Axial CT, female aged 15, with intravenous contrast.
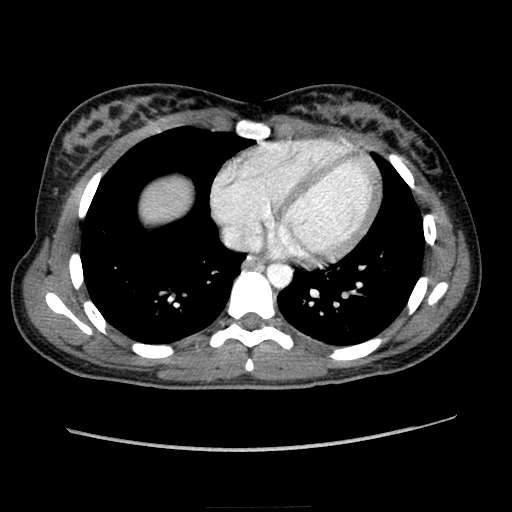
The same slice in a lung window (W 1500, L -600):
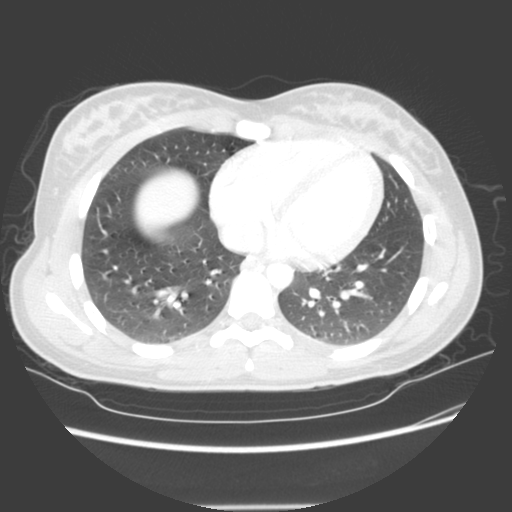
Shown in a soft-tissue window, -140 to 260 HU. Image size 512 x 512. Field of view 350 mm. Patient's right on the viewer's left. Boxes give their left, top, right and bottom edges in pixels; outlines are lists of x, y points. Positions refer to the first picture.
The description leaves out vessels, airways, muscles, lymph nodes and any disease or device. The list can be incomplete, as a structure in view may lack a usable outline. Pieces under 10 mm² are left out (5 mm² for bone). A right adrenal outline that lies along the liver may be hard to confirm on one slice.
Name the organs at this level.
Right breast, right lung, liver, heart, spinal canal, esophagus, left lung and left breast.
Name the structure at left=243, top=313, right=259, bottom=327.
Spinal canal.
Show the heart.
Outline (296, 140) (331, 141) (357, 148) (370, 158) (380, 177) (379, 205) (370, 225) (349, 251) (324, 263) (298, 263) (237, 245) (222, 232) (211, 210) (212, 185) (228, 161) (251, 148); 79.4 cm².
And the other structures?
Right breast: outline (174, 89) (203, 96) (211, 103) (178, 109) (138, 125) (114, 140) (69, 180) (63, 183) (54, 180) (54, 157) (67, 131) (86, 110) (125, 94); 25.1 cm²
Right lung: outline (175, 128) (211, 134) (224, 132) (251, 142) (219, 166) (207, 194) (209, 218) (217, 229) (219, 241) (243, 258) (239, 272) (231, 280) (225, 304) (210, 322) (192, 333) (177, 338) (173, 335) (165, 342) (144, 341) (113, 325) (92, 300) (82, 265) (84, 223) (98, 187) (110, 169) (137, 144) with a hole (165, 169) (180, 169) (194, 178) (198, 186) (198, 203) (187, 218) (167, 228) (157, 238) (148, 236) (139, 228) (133, 207) (141, 185) with a hole (213, 269) (222, 271) (211, 276) (209, 273) with a hole (166, 287) (178, 289) (177, 299) (183, 308) (181, 314) (160, 301) (157, 304) (153, 302) (156, 291) with a hole (184, 290) (188, 294) (185, 300) (180, 296) with a hole (159, 307) (160, 315) (154, 318) (153, 313); 100.7 cm²
Liver: left=139, top=175, right=193, bottom=226; 9.8 cm²
Esophagus: left=243, top=256, right=265, bottom=267
Left lung: outline (377, 156) (407, 185) (419, 211) (423, 233) (421, 268) (405, 304) (380, 331) (359, 341) (349, 342) (346, 339) (342, 343) (334, 343) (326, 335) (315, 337) (293, 325) (284, 316) (278, 295) (294, 281) (296, 272) (321, 272) (328, 280) (328, 275) (341, 269) (340, 262) (368, 233) (384, 199) (384, 179) (375, 159) with a hole (359, 263) (368, 266) (357, 272) (355, 268) with a hole (358, 279) (364, 283) (362, 290) (369, 297) (351, 296) (342, 300) (339, 292) (353, 287) with a hole (310, 287) (316, 287) (321, 295) (312, 308) (301, 304) (303, 297) (309, 297) (307, 290) with a hole (334, 297) (341, 304) (337, 313) (331, 307); 55.1 cm²
Left breast: outline (345, 90) (353, 91) (361, 99) (379, 103) (387, 113) (397, 116) (416, 131) (436, 151) (441, 174) (426, 174) (413, 157) (390, 138) (357, 131) (318, 117) (286, 111) (290, 104) (306, 92) (337, 93); 20.8 cm²
Bones: outline (50, 292) (55, 294) (82, 323) (90, 328) (90, 334) (84, 332) (66, 315) (55, 312) (47, 304) (46, 295); left=69, top=254, right=82, bottom=288; outline (97, 173) (100, 173) (97, 187) (84, 215) (80, 216) (78, 212) (79, 201) (88, 182); outline (86, 302) (90, 302) (93, 304) (102, 316) (105, 322) (104, 333) (100, 331) (87, 316) (84, 309) (84, 304); left=133, top=343, right=172, bottom=358; outline (232, 324) (236, 324) (242, 329) (249, 332) (254, 330) (260, 330) (265, 326) (271, 326) (289, 336) (292, 345) (289, 348) (285, 348) (275, 340) (265, 339) (258, 344) (247, 346) (236, 338) (227, 338) (219, 346) (212, 346) (210, 344) (212, 337) (217, 332) (228, 328); left=228, top=271, right=274, bottom=318; outline (242, 121) (253, 124) (261, 124) (268, 128) (269, 133) (267, 136) (259, 140) (260, 142) (264, 143) (263, 145) (259, 143) (257, 139) (253, 137) (247, 137) (239, 133) (237, 126); left=245, top=359, right=253, bottom=370; outline (374, 339) (379, 339) (379, 344) (372, 351) (364, 356) (351, 360) (336, 360) (331, 357) (331, 355) (337, 349) (354, 346); outline (391, 155) (394, 155) (399, 158) (409, 170) (413, 177) (413, 187) (411, 187) (406, 182) (392, 164) (389, 157); outline (421, 278) (427, 279) (426, 291) (417, 307) (410, 313) (408, 301) (417, 282); left=424, top=215, right=436, bottom=244; outline (441, 282) (444, 282) (447, 285) (447, 287) (438, 299) (432, 304) (430, 304) (428, 302) (428, 298) (434, 288)
Skin surface: outline (150, 82) (190, 86) (248, 102) (265, 100) (306, 86) (347, 84) (380, 94) (399, 106) (432, 136) (445, 154) (473, 219) (479, 243) (481, 281) (477, 300) (463, 326) (436, 352) (405, 369) (301, 389) (147, 387) (75, 375) (39, 354) (23, 338) (16, 325) (10, 288) (16, 265) (34, 238) (36, 200) (51, 141) (63, 120) (87, 99) (120, 86)